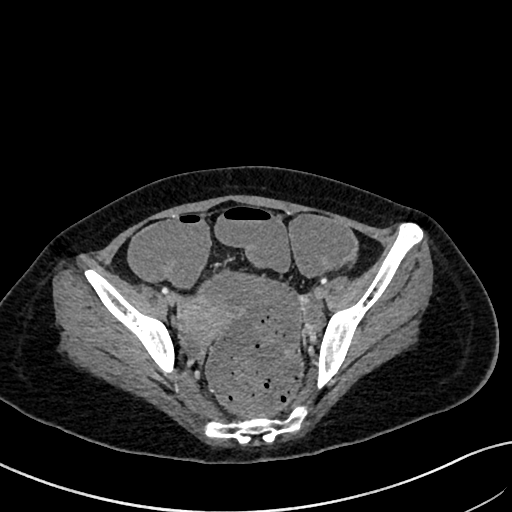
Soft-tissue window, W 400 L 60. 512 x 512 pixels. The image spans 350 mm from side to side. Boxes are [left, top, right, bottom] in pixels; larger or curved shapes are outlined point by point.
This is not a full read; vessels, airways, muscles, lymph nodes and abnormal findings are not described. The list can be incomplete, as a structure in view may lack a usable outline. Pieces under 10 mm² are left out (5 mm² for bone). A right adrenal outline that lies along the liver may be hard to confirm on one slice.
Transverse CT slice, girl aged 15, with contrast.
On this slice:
Large bowel: outline 188,213 197,213 205,220 210,236 207,259 193,285 183,290 168,281 153,283 139,277 127,262 132,237 151,224; outline 231,272 274,280 292,288 301,295 302,316 301,354 281,361 256,378 243,392 233,412 213,394 206,378 205,363 214,342 235,319 236,313 195,296 177,302 210,277; outline 236,206 269,211 287,229 290,221 301,214 338,220 349,227 357,239 355,260 344,269 315,277 305,276 292,254 288,269 282,273 254,267 242,248 221,243 214,232 214,224 222,213
Rectum: outline 295,359 299,359 302,362 303,378 292,399 280,411 265,417 240,417 236,414 236,409 242,397 260,377 276,366
Uterus with cervix: outline 192,298 202,300 215,308 231,312 235,315 230,322 207,344 201,343 185,329 178,317 178,308 180,304 183,301
Gonads: outline 180,330 185,330 201,345 202,351 199,355 191,358 185,352 179,340; outline 309,292 312,292 315,297 322,303 321,311 325,316 325,325 319,329 315,329 308,324 303,317 303,301
Bone: outline 91,269 106,280 140,313 152,317 164,325 173,346 174,357 171,371 164,371 155,362 139,338 104,305 86,277 85,272; outline 297,407 302,407 306,412 299,423 299,427 292,431 283,431 278,433 269,442 263,438 267,433 266,432 250,434 243,433 243,436 249,437 249,440 245,443 239,442 235,437 215,437 206,434 207,425 211,422 229,425 239,424 245,421 260,418 282,422 287,420; outline 403,224 415,224 422,232 421,239 405,253 381,295 358,322 337,371 319,387 319,355 328,322 336,312 355,305 367,291
Body surface (skin): outline 234,166 271,166 324,176 413,208 433,219 475,272 495,313 499,348 493,370 481,388 454,407 365,441 305,457 260,463 195,463 125,453 42,423 2,402 0,300 43,249 71,225 146,184 186,172